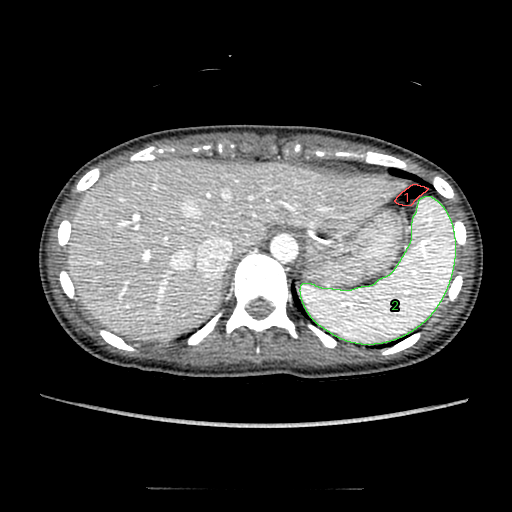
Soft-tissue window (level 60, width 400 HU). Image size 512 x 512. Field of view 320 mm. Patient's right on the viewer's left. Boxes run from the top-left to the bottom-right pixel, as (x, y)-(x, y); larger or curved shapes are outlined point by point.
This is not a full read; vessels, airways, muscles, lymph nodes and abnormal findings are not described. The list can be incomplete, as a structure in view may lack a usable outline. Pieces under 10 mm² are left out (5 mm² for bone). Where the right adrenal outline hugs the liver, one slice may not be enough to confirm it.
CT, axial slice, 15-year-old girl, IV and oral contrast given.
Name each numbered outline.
1: large intestine
2: spleen
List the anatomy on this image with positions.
- Liver: outline (172, 158) (266, 161) (398, 177) (409, 182) (350, 230) (269, 222) (265, 240) (240, 248) (232, 255) (224, 274) (221, 300) (212, 315) (166, 341) (131, 341) (104, 327) (78, 296) (68, 266) (74, 216) (84, 194) (114, 170) (129, 164)
- Spinal canal: outline (259, 296) (267, 298) (273, 304) (273, 309) (271, 312) (260, 320) (254, 318) (246, 309) (247, 303) (251, 299)
- Stomach: outline (385, 206) (396, 210) (403, 223) (401, 251) (385, 273) (346, 288) (325, 286) (298, 277) (304, 258) (302, 230) (351, 232)
- Spleen: outline (424, 196) (431, 196) (444, 207) (455, 238) (451, 278) (431, 315) (407, 334) (374, 344) (346, 341) (318, 325) (302, 303) (300, 285) (311, 283) (322, 288) (350, 290) (371, 285) (388, 275) (410, 242) (412, 217) (418, 200)
- Left lung: (393, 171)-(409, 176)
- Large intestine: outline (412, 184) (424, 186) (428, 189) (420, 195) (411, 205) (402, 205) (396, 203) (394, 201) (396, 197)
- Bones: outline (63, 221) (67, 221) (70, 224) (70, 232) (67, 242) (61, 245) (58, 241) (58, 229); (60, 272)-(73, 297); outline (93, 169) (96, 169) (99, 172) (97, 179) (88, 188) (83, 190) (78, 189) (77, 185) (79, 181) (89, 171); outline (103, 330) (120, 338) (132, 349) (120, 349) (110, 344) (102, 337) (100, 333); (132, 147)-(153, 160); outline (215, 316) (218, 317) (212, 330) (198, 343) (194, 345) (190, 344) (188, 341) (189, 339); outline (254, 251) (278, 262) (285, 272) (289, 295) (285, 312) (293, 324) (295, 336) (285, 328) (274, 325) (260, 331) (244, 325) (229, 332) (226, 329) (227, 322) (237, 303) (233, 290) (236, 269) (239, 263) with a hole (260, 295) (274, 306) (274, 310) (267, 317) (257, 320) (247, 313) (245, 306) (250, 300); (310, 326)-(335, 347); (338, 152)-(348, 155); outline (369, 152) (375, 152) (379, 154) (392, 156) (402, 161) (405, 164) (405, 166) (397, 167) (392, 165) (381, 165) (377, 163) (371, 163) (366, 159); outline (414, 334) (417, 334) (419, 336) (417, 340) (409, 347) (394, 353) (384, 354) (385, 350) (393, 347) (399, 342); outline (437, 177) (444, 180) (451, 187) (453, 191) (453, 195) (451, 197) (445, 197) (436, 189) (434, 186) (434, 179); (448, 276)-(461, 299); (454, 222)-(465, 243)
- Skin surface: outline (219, 124) (313, 126) (364, 134) (414, 152) (444, 171) (457, 184) (471, 207) (483, 251) (481, 282) (475, 303) (453, 338) (430, 357) (406, 367) (374, 375) (318, 379) (284, 374) (184, 377) (119, 367) (84, 350) (54, 315) (40, 278) (40, 239) (54, 201) (78, 170) (114, 146) (161, 130)